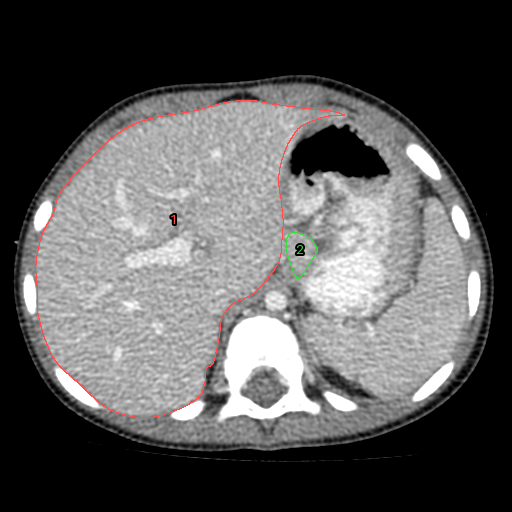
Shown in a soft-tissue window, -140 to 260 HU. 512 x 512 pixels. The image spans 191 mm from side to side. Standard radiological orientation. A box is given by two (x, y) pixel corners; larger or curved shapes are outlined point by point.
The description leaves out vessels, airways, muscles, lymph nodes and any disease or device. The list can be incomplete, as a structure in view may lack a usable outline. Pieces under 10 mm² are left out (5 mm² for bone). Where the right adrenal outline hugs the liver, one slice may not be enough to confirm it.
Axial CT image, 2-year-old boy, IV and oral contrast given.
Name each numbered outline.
1: liver
2: pancreas
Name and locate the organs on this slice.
Liver at outline (236, 100) (330, 110) (344, 115) (329, 115) (302, 125) (287, 144) (278, 175) (283, 218) (279, 261) (254, 293) (233, 303) (223, 314) (215, 357) (205, 369) (205, 381) (198, 398) (179, 409) (154, 417) (134, 417) (112, 411) (66, 373) (48, 349) (37, 313) (35, 264) (40, 237) (60, 191) (115, 134) (148, 118); 81.9 cm². Spinal canal at (245, 366)-(285, 405). The stomach is at outline (334, 117) (347, 118) (380, 138) (409, 165) (419, 183) (419, 250) (409, 285) (404, 291) (392, 295) (378, 312) (366, 318) (327, 315) (313, 309) (302, 298) (300, 283) (314, 259) (325, 248) (326, 241) (311, 237) (310, 217) (297, 220) (288, 214) (281, 187) (282, 165) (296, 134) (309, 124); 29.4 cm². Pancreas at (285, 232)-(317, 278); 1.4 cm². Left adrenal gland: outline (300, 310) (303, 314) (311, 348) (321, 367) (317, 367) (315, 365) (308, 352) (298, 314). Spleen: outline (427, 195) (440, 201) (461, 249) (467, 284) (464, 320) (453, 351) (428, 378) (402, 397) (383, 400) (317, 354) (310, 338) (306, 313) (312, 311) (327, 317) (368, 323) (409, 291) (415, 284) (423, 251) (423, 202); 20.3 cm². The bones are at (23, 274)-(36, 313); (34, 200)-(51, 230); outline (56, 368) (60, 368) (74, 380) (97, 403) (99, 407) (93, 407) (88, 405) (73, 396) (57, 378) (55, 371); (172, 400)-(203, 420); outline (258, 315) (275, 318) (290, 329) (304, 365) (300, 378) (302, 391) (319, 406) (318, 412) (296, 410) (272, 418) (239, 414) (218, 419) (231, 395) (222, 390) (229, 384) (224, 373) (224, 361) (230, 336) (242, 320) with a hole (260, 365) (274, 367) (282, 376) (281, 380) (289, 386) (288, 392) (266, 409) (239, 393) (251, 371); (324, 391)-(355, 411); (406, 144)-(440, 179); (413, 362)-(453, 401); (451, 205)-(469, 239); (467, 271)-(480, 316). The skin surface is at outline (290, 74) (332, 78) (381, 98) (425, 134) (460, 179) (481, 220) (493, 269) (489, 330) (474, 369) (446, 401) (423, 417) (383, 435) (345, 445) (274, 452) (191, 452) (136, 443) (90, 423) (62, 403) (43, 381) (30, 357) (18, 322) (13, 288) (15, 250) (24, 216) (36, 190) (82, 130) (107, 108) (132, 94) (172, 84).